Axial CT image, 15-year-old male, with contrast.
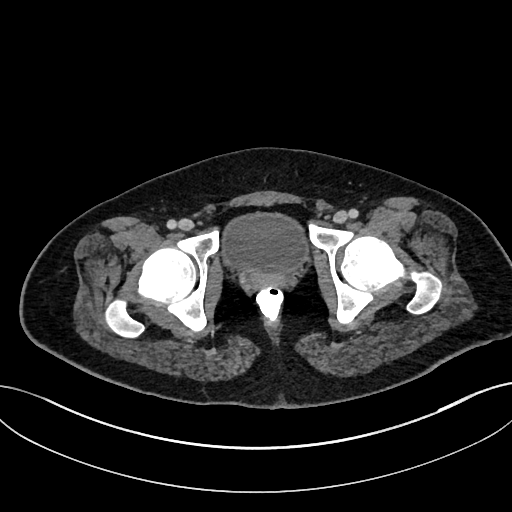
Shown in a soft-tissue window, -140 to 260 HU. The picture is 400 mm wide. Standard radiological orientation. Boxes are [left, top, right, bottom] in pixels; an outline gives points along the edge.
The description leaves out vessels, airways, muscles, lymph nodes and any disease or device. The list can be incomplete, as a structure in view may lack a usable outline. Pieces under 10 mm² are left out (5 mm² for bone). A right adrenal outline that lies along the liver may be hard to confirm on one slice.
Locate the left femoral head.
Outline 365,236 384,241 406,270 425,272 440,281 439,296 427,311 415,314 406,308 417,290 417,284 412,279 398,276 373,291 359,290 347,281 341,271 346,247 352,241.
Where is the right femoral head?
Outline 115,300 124,301 126,303 125,312 127,315 142,325 143,329 141,333 136,337 122,336 118,334 108,324 106,320 106,310 108,306; outline 163,248 182,252 193,264 195,272 194,284 190,291 179,301 172,303 165,303 137,292 145,261 156,251.
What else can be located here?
- Urinary bladder: outline 257,212 284,214 300,224 307,253 293,271 276,276 251,276 235,271 224,260 221,241 227,223 239,216
- Rectum: outline 267,287 278,288 283,294 283,299 279,305 277,316 273,320 262,312 256,300 256,297 259,292
- Other bones: outline 215,230 218,232 218,248 205,260 207,273 203,296 203,312 206,317 206,324 202,329 195,331 168,310 170,304 179,302 187,296 196,280 194,264 179,249 177,244 181,240; outline 310,224 324,228 349,231 353,234 347,242 336,250 334,256 335,272 342,283 359,291 368,292 372,296 372,299 350,322 341,323 337,318 337,293 330,271 328,254 324,249 312,243 309,235
- Skin surface: outline 261,147 307,150 373,166 436,190 468,208 510,256 511,336 465,351 398,387 350,401 300,409 193,405 145,395 94,377 30,340 20,322 22,286 40,252 66,225 94,206 158,176 221,154